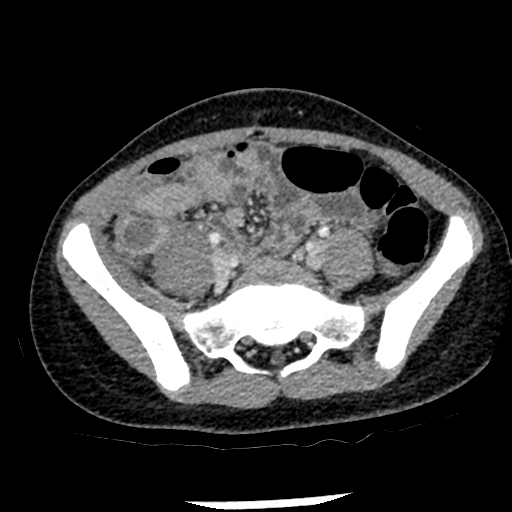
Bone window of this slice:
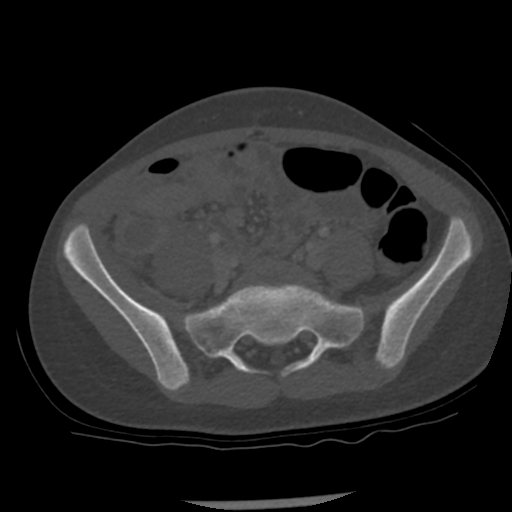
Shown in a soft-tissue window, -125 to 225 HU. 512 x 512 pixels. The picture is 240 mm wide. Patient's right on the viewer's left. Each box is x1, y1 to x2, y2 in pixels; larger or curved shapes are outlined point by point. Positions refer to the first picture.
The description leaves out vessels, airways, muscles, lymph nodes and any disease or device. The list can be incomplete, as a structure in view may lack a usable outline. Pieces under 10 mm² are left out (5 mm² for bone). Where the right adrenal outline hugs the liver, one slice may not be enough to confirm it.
Axial CT image, 7-year-old female, IV contrast given.
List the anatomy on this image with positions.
Small intestine: outline [245, 140, 262, 140, 279, 146, 277, 169, 285, 181, 300, 192, 328, 196, 356, 188, 360, 203, 383, 216, 382, 228, 370, 240, 349, 223, 323, 223, 312, 227, 285, 255, 276, 256, 263, 251, 245, 261, 206, 221, 210, 212, 223, 206, 220, 203, 206, 203, 171, 218, 135, 213, 136, 201, 179, 174, 194, 154]
Large intestine: outline [171, 155, 181, 159, 181, 169, 168, 180, 137, 197, 132, 210, 137, 216, 160, 222, 165, 232, 163, 241, 155, 250, 143, 255, 130, 256, 120, 253, 114, 246, 112, 221, 124, 192, 131, 181, 150, 162]; outline [285, 145, 312, 145, 356, 152, 367, 162, 398, 176, 417, 193, 430, 219, 430, 244, 425, 261, 403, 279, 396, 281, 386, 277, 378, 268, 375, 256, 376, 240, 386, 223, 384, 215, 366, 207, 354, 185, 332, 194, 308, 193, 292, 185, 279, 166]
Bones: outline [79, 224, 87, 226, 97, 254, 114, 281, 137, 302, 164, 317, 188, 368, 187, 383, 170, 390, 158, 381, 147, 350, 129, 324, 66, 259, 63, 254, 64, 241]; outline [284, 284, 302, 285, 338, 304, 360, 307, 363, 327, 349, 344, 329, 347, 307, 367, 284, 376, 281, 372, 287, 366, 305, 359, 312, 351, 317, 337, 311, 331, 303, 330, 288, 341, 273, 344, 263, 343, 248, 334, 240, 337, 233, 345, 233, 352, 248, 367, 258, 370, 250, 373, 238, 370, 225, 357, 208, 356, 184, 327, 183, 320, 188, 314, 205, 311, 237, 290, 250, 285]; outline [454, 216, 463, 220, 471, 236, 472, 255, 451, 274, 431, 298, 412, 328, 403, 357, 393, 367, 386, 368, 376, 359, 386, 308, 431, 265, 443, 245, 450, 220]
Skin surface: outline [258, 87, 304, 90, 342, 102, 444, 163, 483, 195, 510, 236, 511, 252, 510, 301, 487, 361, 468, 382, 430, 403, 381, 418, 336, 425, 235, 436, 127, 427, 87, 413, 66, 398, 51, 381, 37, 355, 30, 328, 32, 277, 56, 212, 78, 184, 157, 121, 204, 98]